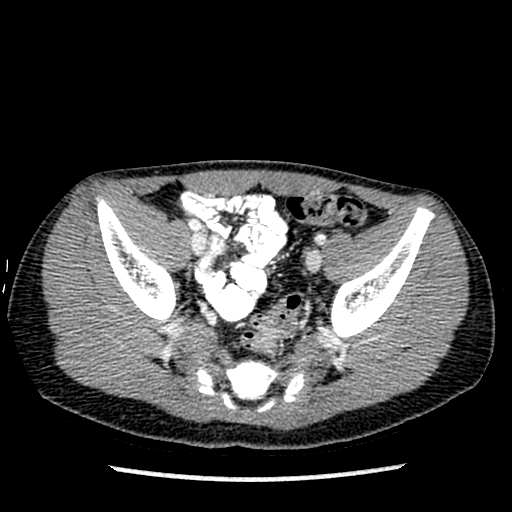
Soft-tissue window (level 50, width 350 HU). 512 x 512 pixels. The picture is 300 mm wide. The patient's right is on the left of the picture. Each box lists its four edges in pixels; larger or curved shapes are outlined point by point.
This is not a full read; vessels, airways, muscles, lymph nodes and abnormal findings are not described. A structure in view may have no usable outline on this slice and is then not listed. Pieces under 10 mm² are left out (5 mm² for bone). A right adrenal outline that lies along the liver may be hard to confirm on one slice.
Axial CT, boy aged 12, IV and oral contrast given.
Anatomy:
Small intestine: outline (187, 189) (208, 199) (258, 192) (269, 194) (276, 200) (275, 210) (290, 228) (287, 243) (264, 268) (267, 278) (265, 291) (242, 319) (224, 319) (195, 280) (194, 265) (206, 250) (209, 230) (183, 207) (180, 194); 30.6 cm²
Large intestine: outline (293, 291) (299, 291) (303, 295) (299, 323) (294, 332) (278, 340) (274, 357) (265, 357) (242, 348) (240, 337) (250, 320) (250, 316) (261, 314) (279, 298); left=285, top=194, right=366, bottom=227; 16.9 cm²
Bones: outline (101, 200) (111, 208) (132, 243) (150, 260) (161, 266) (171, 278) (175, 304) (164, 320) (158, 320) (143, 312) (116, 277) (107, 256) (99, 225) (98, 204); left=197, top=369, right=213, bottom=394; left=222, top=394, right=233, bottom=408; left=226, top=362, right=276, bottom=398; left=259, top=401, right=273, bottom=411; outline (299, 374) (302, 374) (303, 385) (296, 393) (292, 395) (295, 398) (294, 400) (286, 401) (284, 397) (286, 395) (288, 385) (294, 377); outline (418, 208) (426, 209) (433, 217) (425, 230) (412, 266) (393, 301) (365, 329) (350, 336) (339, 336) (331, 321) (331, 309) (338, 290) (344, 283) (373, 269) (392, 250)
Skin surface: outline (222, 159) (312, 164) (423, 188) (440, 196) (473, 239) (493, 288) (495, 337) (489, 359) (476, 383) (442, 407) (392, 429) (346, 443) (293, 451) (210, 450) (143, 439) (98, 425) (50, 402) (34, 383) (22, 359) (8, 316) (8, 298) (16, 268) (40, 223) (77, 183) (97, 172)